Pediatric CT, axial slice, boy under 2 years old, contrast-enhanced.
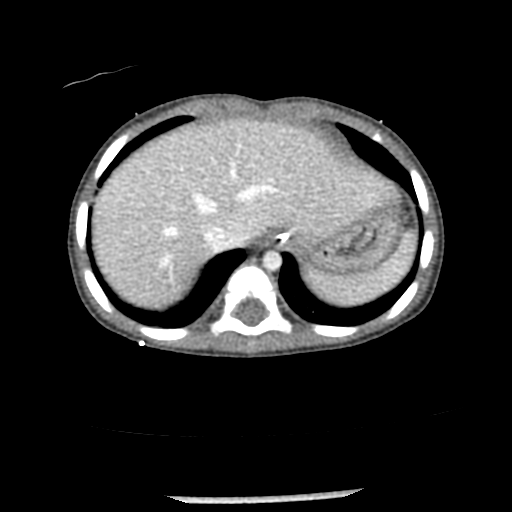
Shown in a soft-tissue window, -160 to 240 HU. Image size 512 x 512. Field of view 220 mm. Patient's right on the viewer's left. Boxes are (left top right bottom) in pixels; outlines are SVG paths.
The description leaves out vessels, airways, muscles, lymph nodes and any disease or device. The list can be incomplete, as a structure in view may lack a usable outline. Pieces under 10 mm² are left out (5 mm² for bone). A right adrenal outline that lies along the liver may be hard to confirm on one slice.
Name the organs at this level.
Liver, right lung, vertebral canal, esophagus, left lung, spleen and stomach.
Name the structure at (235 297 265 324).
Vertebral canal.
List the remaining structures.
Liver: outline M230 117L264 118L305 128L316 134L346 163L390 181L398 189L400 199L307 247L302 246L287 227H270L252 241L223 249L208 258L186 292L172 304L153 309L128 301L102 273L94 255L93 212L100 189L123 161L154 140L190 124Z
Right lung: outline M235 250H240L243 253V257L228 274L210 302L196 313L190 311L185 315L182 314V307L190 298L214 259L222 254Z
Esophagus: (256 227 293 249)
Left lung: outline M286 254L294 259L299 278L305 288L321 303L337 310H348L370 304L396 289L406 279H409L399 296L377 315L356 323H322L300 315L284 297L280 289L279 277Z; outline M356 132L362 134L381 146L399 163L409 177L411 183L410 192L397 181L376 168L358 154L351 141L352 135Z
Spleen: outline M409 227L415 231V247L411 263L396 284L376 297L349 306L335 305L319 298L306 283L303 267L307 263L331 274H350L375 268L398 247L404 232Z
Stomach: outline M396 204H400L403 210V230L391 251L377 264L356 271L334 272L316 267L308 258L306 251L308 248L320 244L370 214Z
Bone: (76 202 87 247); (85 270 111 311); outline M122 136H127L124 143L106 167L96 177L95 173L103 155L108 148Z; (141 327 186 340); outline M251 266L260 269L266 275L275 294L277 310L280 316L289 324V331L269 329L259 334H243L234 330H224L215 333L212 330V326L224 314L225 296L229 292L228 284L231 278L238 270Z with a hole M250 294L258 297L270 312L264 320L254 327L246 326L229 314L242 298Z; (315 326 355 336); outline M414 283L417 285V287L412 298L402 310L393 317L389 318L388 315L393 306L408 288Z; (411 170 428 211); (421 231 433 267)
Body surface (skin): outline M200 94H237L258 99L288 96L319 98L358 112L392 132L427 177L441 214L443 255L435 286L423 308L404 323L360 343L273 357H210L168 351L135 341L101 323L82 300L70 263L68 232L78 187L96 155L123 126L155 108Z